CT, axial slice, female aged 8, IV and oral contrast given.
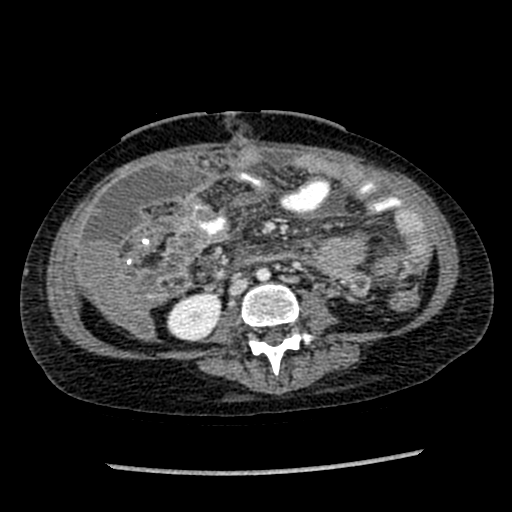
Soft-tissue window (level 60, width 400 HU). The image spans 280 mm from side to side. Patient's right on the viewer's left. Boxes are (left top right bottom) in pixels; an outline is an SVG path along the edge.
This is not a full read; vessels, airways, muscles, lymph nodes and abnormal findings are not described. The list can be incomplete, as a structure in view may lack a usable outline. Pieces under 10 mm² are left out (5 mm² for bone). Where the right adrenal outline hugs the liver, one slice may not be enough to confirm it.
Anatomy:
| Label | Position |
|---|---|
| Right kidney | (167 293 220 340) |
| Skeleton | (241 284 299 326); outline M295 334L300 337L299 346L297 349L287 348L283 352L279 361V369L276 374L272 369V364L267 355L264 352H260L257 355L254 354L249 343L253 340L258 342H265L268 345L275 347L286 338H290Z |
| Outer skin contour | outline M255 110L302 112L333 121L401 155L429 175L455 200L477 231L491 267L493 308L480 340L422 383L378 399L325 409L251 417H181L103 407L80 401L61 391L33 357L20 319V284L26 256L54 201L87 164L140 126L193 112Z |